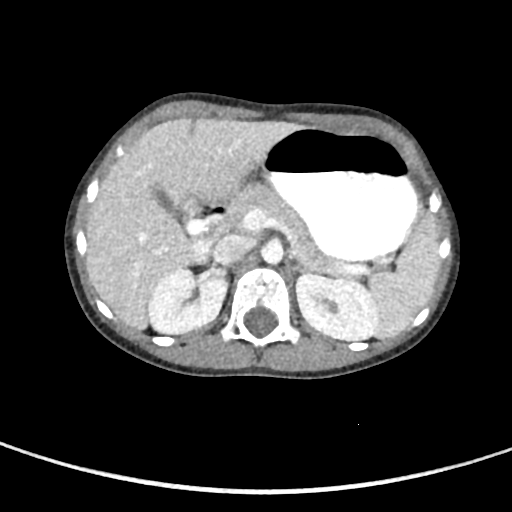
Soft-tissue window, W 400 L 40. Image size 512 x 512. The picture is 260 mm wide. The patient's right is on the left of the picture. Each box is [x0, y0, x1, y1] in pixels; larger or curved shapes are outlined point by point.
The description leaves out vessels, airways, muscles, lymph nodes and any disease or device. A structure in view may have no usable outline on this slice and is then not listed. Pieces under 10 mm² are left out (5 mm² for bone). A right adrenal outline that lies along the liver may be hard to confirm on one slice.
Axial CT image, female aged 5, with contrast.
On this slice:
[{"structure": "liver", "location": ["outline 180,119 189,119 192,129 199,119 282,121 301,126 274,139 249,173 219,185 203,196 191,193 177,201 163,185 154,183 150,187 153,202 176,220 188,237 193,265 172,269 154,283 145,308 148,326 140,329 122,321 100,297 90,280 87,221 102,182 129,149 156,126"], "area": "about 50.1 cm² on this slice"},
{"structure": "right kidney", "location": ["outline 180,269 190,271 195,280 193,292 182,300 180,304 182,306 195,301 200,296 198,287 210,276 219,275 227,279 225,294 218,312 205,324 185,333 163,334 155,330 150,323 148,301 158,281 166,274"], "area": "about 9.6 cm² on this slice"},
{"structure": "gallbladder", "location": ["[152, 185, 175, 213]"], "area": "about 1.2 cm² on this slice"},
{"structure": "stomach", "location": ["[180, 198, 198, 214]", "[207, 181, 239, 199]", "outline 304,127 373,134 389,140 401,151 419,195 420,210 397,249 359,262 329,257 319,249 298,214 270,186 261,170 265,152 283,135"], "area": "about 41.5 cm² on this slice"},
{"structure": "duodenum", "location": ["outline 203,203 223,204 228,208 228,213 214,222 210,227 209,233 213,238 213,245 209,259 205,263 197,264 192,255 191,237 184,228 183,220"], "area": "about 4.0 cm² on this slice"},
{"structure": "pancreas", "location": ["outline 252,183 259,183 267,187 293,211 303,224 314,246 323,256 338,262 346,272 362,279 358,281 346,276 315,272 303,266 294,255 288,229 259,207 248,210 241,219 240,224 246,229 244,233 232,232 215,237 211,230 217,222 230,214 230,201"], "area": "about 9.2 cm² on this slice"},
{"structure": "spinal canal", "location": ["[244, 308, 275, 337]"]},
{"structure": "left adrenal gland", "location": ["[294, 265, 308, 272]"]},
{"structure": "left kidney", "location": ["outline 304,274 344,278 362,285 370,293 378,311 379,320 373,333 363,339 343,340 328,336 314,328 303,316 296,294 296,282"], "area": "about 11.0 cm² on this slice"},
{"structure": "spleen", "location": ["outline 424,210 428,210 433,216 438,236 438,265 431,293 406,326 392,335 377,338 375,335 380,323 380,312 368,280 381,266 387,266 394,271 398,257"], "area": "about 12.9 cm² on this slice"},
{"structure": "skeleton", "location": ["[76, 232, 86, 254]", "[87, 181, 98, 201]", "[97, 300, 112, 317]", "[153, 337, 173, 346]", "outline 257,268 270,269 283,280 288,296 289,325 299,334 295,342 288,338 256,345 240,337 224,339 222,330 228,324 232,314 237,283 244,274 with a hole 262,304 276,313 279,324 265,337 258,339 246,329 242,320 243,315 251,307", "[349, 342, 367, 350]", "[413, 308, 428, 325]", "[430, 194, 439, 211]", "[439, 240, 449, 257]"]},
{"structure": "outer skin contour", "location": ["outline 183,92 205,92 272,103 318,102 361,106 392,117 415,136 449,197 460,241 459,269 449,301 435,325 419,342 377,365 331,377 199,376 177,373 143,361 113,344 94,327 78,302 66,265 64,229 72,196 95,155 130,117 155,100"]}]